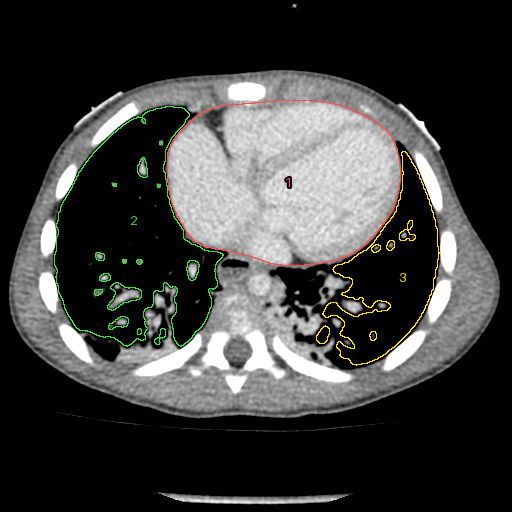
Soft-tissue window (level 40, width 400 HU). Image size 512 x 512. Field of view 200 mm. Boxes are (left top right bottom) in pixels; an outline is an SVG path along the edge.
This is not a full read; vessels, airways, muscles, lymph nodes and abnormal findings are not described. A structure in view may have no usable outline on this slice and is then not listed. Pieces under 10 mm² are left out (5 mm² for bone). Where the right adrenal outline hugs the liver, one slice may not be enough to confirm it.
Axial CT image, boy aged 3, IV and oral contrast given.
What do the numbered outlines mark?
1: heart
2: right lung
3: left lung
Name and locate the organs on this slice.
| Label | Position |
|---|---|
| Vertebral canal | (224 338 251 363) |
| Right lung | outline M165 106L182 107L189 113L165 150L163 170L173 215L186 240L223 255L214 270L217 286L208 290L211 307L207 317L187 342L180 346L174 340L171 318L176 311L174 296L177 289L165 282L162 291L153 293L152 306L143 312L147 327L145 339L137 338L126 346L113 337L79 330L68 316L55 277L56 223L63 200L92 153L129 120Z with a hole M190 260L199 265L192 280L186 269Z with a hole M116 282L139 289L141 296L109 309L107 306L115 294L110 287Z; (154 328 165 344) |
| Left lung | (316 325 329 343); outline M402 151L407 153L419 174L435 219L439 253L433 289L415 325L394 347L377 359L356 365L341 357L336 347L338 341L354 347L347 337L339 333L344 322L336 315L325 317L322 313L330 302H336L354 316L374 309L386 310L390 306L378 300L368 307L361 297L354 299L342 295L352 280L332 269L365 250L396 210L402 189Z |
| Heart | outline M277 100L322 101L348 107L385 128L395 143L400 182L393 208L376 233L349 255L321 263L282 265L206 247L188 235L174 210L167 182V152L178 132L195 116L216 106Z |
| Esophagus | (217 255 253 282) |
| Bone | (39 273 57 311); (40 220 55 255); (56 165 75 198); (60 324 91 362); outline M130 103H132L135 106L137 112L122 122L98 143L93 144L92 140L99 129L110 118Z; outline M198 334L201 340L199 347L179 367L156 375H137L135 373L142 366L183 348Z; (192 370 199 375); (202 332 228 369); (226 375 245 392); (228 82 265 100); outline M254 330H258L263 335L267 352L273 362L272 366L278 370L283 371L281 377H276L270 370L262 367L253 370H247L244 368L246 362L251 357L253 351L251 344L246 339L245 336L246 334Z; outline M275 338H278L285 347L298 357L348 374L350 376L349 379L340 382L319 380L317 378L295 370L275 350Z; outline M418 331H422L425 333L421 343L415 351L393 368L388 370L385 369L384 365L387 357L406 339Z; outline M417 153L423 156L436 177L440 188L442 200V205L439 210L436 209L432 203L420 173L416 161Z; (428 280 450 321); (440 231 456 271) |
| Body surface (skin) | outline M269 69L312 71L357 82L397 102L423 124L437 144L459 201L497 271V304L482 334L453 364L417 385L351 410L295 419L175 417L92 389L52 367L29 347L18 332L10 310L9 283L26 220L50 162L68 134L96 106L132 88L185 76Z |